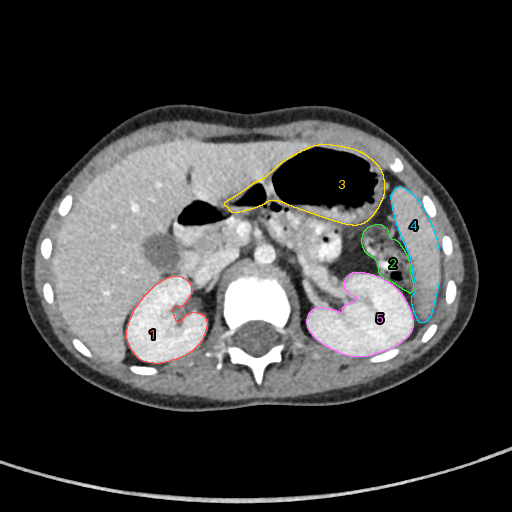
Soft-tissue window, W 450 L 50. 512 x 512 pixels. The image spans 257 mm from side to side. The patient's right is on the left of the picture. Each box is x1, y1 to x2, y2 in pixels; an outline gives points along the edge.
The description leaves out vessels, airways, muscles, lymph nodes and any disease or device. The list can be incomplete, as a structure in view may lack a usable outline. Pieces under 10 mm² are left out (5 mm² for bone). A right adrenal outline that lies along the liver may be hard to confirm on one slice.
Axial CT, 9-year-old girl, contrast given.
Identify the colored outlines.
1: right kidney
2: large intestine
3: stomach
4: spleen
5: left kidney
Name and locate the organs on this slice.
| Label | Position |
|---|---|
| Liver | outline [174, 140, 214, 144, 312, 143, 286, 156, 263, 176, 225, 200, 195, 198, 188, 201, 172, 215, 166, 229, 151, 231, 141, 237, 139, 251, 162, 277, 142, 294, 125, 317, 122, 325, 123, 357, 117, 363, 111, 362, 91, 350, 71, 329, 62, 313, 53, 271, 56, 241, 76, 201, 98, 175, 140, 149] |
| Right kidney | outline [170, 276, 185, 278, 192, 290, 182, 306, 173, 307, 175, 319, 179, 322, 188, 313, 200, 313, 207, 321, 205, 333, 192, 351, 179, 358, 160, 363, 143, 361, 134, 354, 127, 342, 127, 325, 142, 297, 155, 284] |
| Gallbladder | outline [157, 231, 172, 235, 179, 241, 181, 245, 181, 262, 179, 267, 171, 273, 165, 273, 156, 270, 145, 258, 141, 251, 142, 238, 150, 233] |
| Duodenum | outline [195, 199, 221, 202, 235, 218, 223, 227, 222, 244, 208, 253, 194, 271, 187, 275, 180, 271, 184, 254, 180, 240, 173, 234, 173, 217, 182, 207] |
| Stomach | outline [318, 144, 353, 148, 367, 155, 381, 169, 383, 198, 374, 214, 364, 223, 341, 223, 277, 200, 239, 212, 231, 212, 224, 205, 225, 201, 263, 178, 285, 159] |
| Pancreas | x1=224 y1=218 x2=244 y2=246 |
| Spinal canal | outline [253, 320, 263, 320, 269, 322, 274, 326, 278, 335, 278, 339, 273, 347, 261, 356, 251, 355, 242, 350, 237, 344, 234, 336, 240, 327, 247, 322] |
| Small intestine | outline [272, 201, 339, 224, 343, 229, 339, 257, 331, 263, 323, 264, 276, 243, 264, 229, 257, 214, 259, 208] |
| Left kidney | outline [352, 272, 379, 276, 404, 297, 411, 311, 413, 327, 409, 335, 397, 345, 372, 355, 352, 356, 324, 345, 309, 331, 306, 319, 312, 309, 323, 307, 341, 312, 344, 305, 356, 299, 344, 289, 344, 280] |
| Large intestine | outline [374, 224, 381, 224, 387, 228, 389, 236, 397, 240, 404, 249, 409, 260, 414, 288, 410, 293, 381, 276, 378, 272, 375, 259, 364, 251, 361, 243, 362, 233, 367, 227] |
| Spleen | outline [399, 186, 413, 194, 423, 206, 433, 227, 439, 249, 439, 284, 431, 315, 425, 322, 417, 320, 412, 308, 411, 296, 415, 290, 415, 283, 411, 261, 392, 210, 390, 195] |
| Bones | x1=41 y1=238 x2=51 y2=258; x1=43 y1=283 x2=53 y2=303; x1=58 y1=195 x2=72 y2=215; x1=73 y1=339 x2=90 y2=356; x1=131 y1=366 x2=156 y2=375; outline [255, 275, 262, 279, 275, 279, 285, 293, 289, 313, 281, 328, 282, 330, 262, 319, 252, 319, 244, 322, 232, 333, 226, 335, 230, 331, 224, 316, 225, 294, 228, 286, 240, 277]; outline [280, 345, 282, 346, 280, 350, 280, 360, 278, 362, 270, 362, 264, 367, 261, 381, 259, 383, 256, 380, 253, 370, 247, 364, 232, 362, 230, 353, 228, 351, 229, 348, 236, 347, 248, 355, 258, 358, 265, 355, 272, 348]; x1=371 y1=349 x2=398 y2=362; x1=390 y1=158 x2=403 y2=171; x1=422 y1=324 x2=436 y2=342; x1=423 y1=196 x2=436 y2=216; x1=442 y1=236 x2=452 y2=255; x1=446 y1=280 x2=456 y2=303 |
| Skin surface | outline [172, 104, 238, 112, 329, 106, 362, 116, 403, 145, 450, 195, 463, 218, 475, 253, 475, 303, 465, 327, 447, 351, 428, 368, 403, 383, 363, 399, 334, 405, 255, 405, 212, 411, 175, 411, 124, 399, 93, 385, 71, 370, 45, 342, 26, 306, 22, 288, 22, 252, 28, 229, 50, 189, 103, 136, 140, 112] |